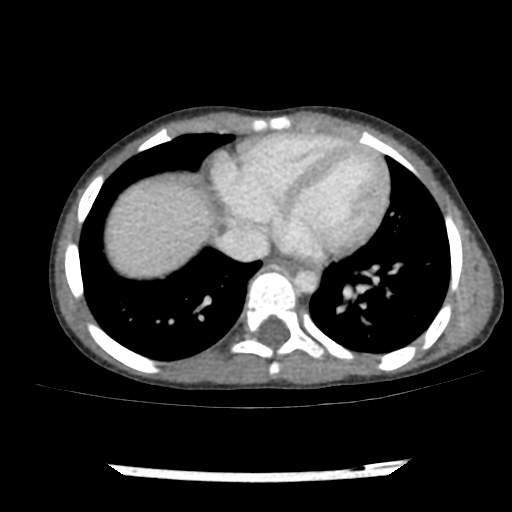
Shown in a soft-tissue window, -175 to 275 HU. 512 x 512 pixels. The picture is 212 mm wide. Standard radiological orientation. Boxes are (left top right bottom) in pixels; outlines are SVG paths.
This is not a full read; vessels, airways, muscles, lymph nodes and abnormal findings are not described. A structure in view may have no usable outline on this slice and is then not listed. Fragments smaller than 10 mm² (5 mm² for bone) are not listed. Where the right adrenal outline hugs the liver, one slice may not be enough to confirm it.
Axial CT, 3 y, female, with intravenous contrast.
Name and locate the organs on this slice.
The spinal canal is at (255 315 289 346). Right lung at outline M185 134H219L230 139L209 152L197 169H167L147 175L117 195L102 229L101 251L108 265L116 275L127 280H162L205 248H212L237 262L257 261L260 265L246 283L239 315L218 340L192 355L161 360L126 347L111 337L96 320L84 293L79 244L84 223L107 179L133 156Z with a hole M206 294L212 302L201 310L204 319L200 321L192 312Z. The left lung is at outline M390 159L411 173L433 199L445 227L449 276L441 304L426 327L403 345L374 351L364 344L345 345L325 333L310 312V301L320 289L329 268L345 262L364 248L386 215L397 220L402 217L394 209L389 211L392 203Z with a hole M397 259H406L408 263L397 276H386L383 272Z with a hole M374 261L382 264L383 280L397 295L388 301L381 299L383 293L378 290L365 294L368 308L364 314L374 323L369 340L365 336L367 331L357 318V308L336 317L333 307L341 300L339 292L347 271L354 267H367Z. Heart: outline M281 131H314L341 136L368 146L384 160L388 193L383 215L372 233L350 252L329 261L311 262L278 251L262 238L234 228L226 219L212 185L216 154L244 137Z. Esophagus: (279 255 311 272). Liver: outline M180 173L197 174L206 181L219 210L220 228L192 256L167 273L152 278L122 275L110 263L105 249V231L111 210L122 193L137 182Z. Skeleton at (65 245 82 296); (78 177 101 220); outline M91 325L101 330L121 346L149 360L155 368V371H140L126 365L110 355L98 344L92 336L89 329Z; (140 130 169 149); (233 340 271 356); outline M268 273L279 274L291 285L294 302L290 309L295 314L301 331L322 350L319 356H313L300 348L280 353L279 350L290 338V330L286 323L273 313L264 318L254 330L250 328L248 324V312L250 310L248 303L252 284L259 276Z; (254 120 266 129); (270 118 289 128); outline M305 315L325 336L346 350L351 355V357L344 358L332 354L320 341L308 331L304 325Z; outline M365 132L395 150L411 165L412 169L390 155L362 143L360 139Z; (379 347 414 369); (424 306 450 347); outline M448 218L451 219L458 231L461 241L462 252L461 271L457 286L454 289L452 287V264L450 254V242L446 227V220Z. Outer skin contour at outline M209 106L348 108L384 120L422 144L447 173L489 246L499 270L503 301L499 317L486 339L465 355L418 375L380 383L309 390L224 391L161 387L116 373L82 352L63 329L54 310L49 287L52 242L70 194L100 157L139 128L173 112Z.